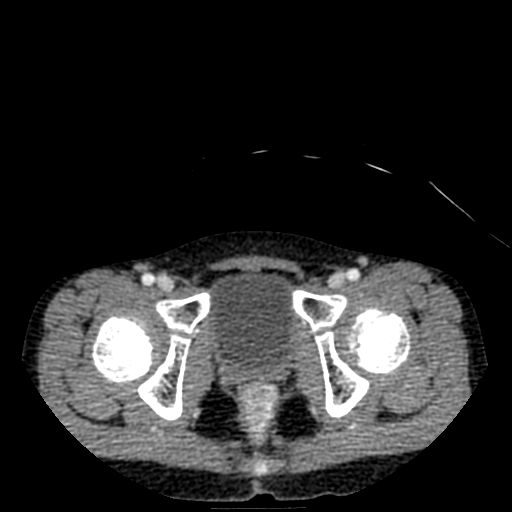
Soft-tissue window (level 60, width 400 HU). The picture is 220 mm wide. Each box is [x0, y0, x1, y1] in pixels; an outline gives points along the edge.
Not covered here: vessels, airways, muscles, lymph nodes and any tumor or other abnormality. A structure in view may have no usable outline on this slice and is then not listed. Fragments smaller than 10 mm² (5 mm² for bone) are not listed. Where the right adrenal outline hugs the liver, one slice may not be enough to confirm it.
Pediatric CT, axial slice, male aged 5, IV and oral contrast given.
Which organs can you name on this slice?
Head of the right femur, bladder, rectum and head of the left femur.
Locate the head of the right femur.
Outline 114,317 127,319 140,326 152,344 151,365 147,372 124,382 115,382 105,377 96,367 92,355 98,331 107,320.
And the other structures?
Bladder: outline 240,274 279,276 291,285 292,343 287,362 279,369 254,375 236,373 223,365 216,351 211,322 212,285 221,278
Rectum: [241, 382, 276, 423]
Head of the left femur: outline 371,308 397,315 405,324 409,334 407,356 397,367 386,373 372,373 359,368 347,345 348,333 355,318
Remaining bones: outline 172,335 189,339 190,341 187,347 182,380 182,411 177,418 168,420 157,414 140,397 137,389 165,361; [156, 292, 209, 333]; [293, 290, 346, 331]; outline 326,332 333,333 333,344 337,356 352,371 369,383 366,392 356,404 347,413 339,417 330,415 325,408 326,389 315,337 321,336
Body surface (skin): outline 244,230 288,232 346,248 414,260 451,276 465,290 473,305 483,339 484,364 469,396 447,425 419,452 393,471 359,489 302,501 260,500 240,505 167,495 123,474 86,447 55,414 30,375 23,350 26,329 36,303 55,282 75,272 149,256 211,234